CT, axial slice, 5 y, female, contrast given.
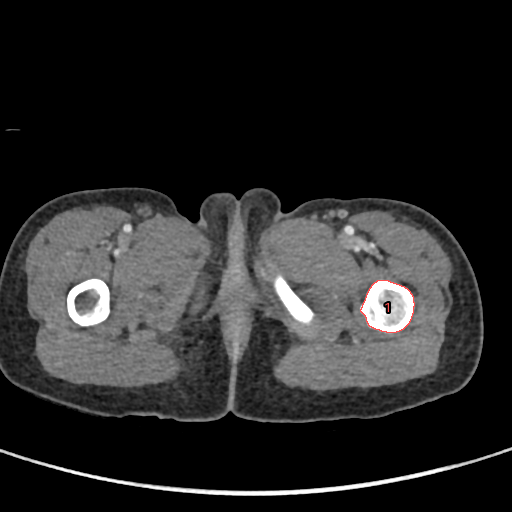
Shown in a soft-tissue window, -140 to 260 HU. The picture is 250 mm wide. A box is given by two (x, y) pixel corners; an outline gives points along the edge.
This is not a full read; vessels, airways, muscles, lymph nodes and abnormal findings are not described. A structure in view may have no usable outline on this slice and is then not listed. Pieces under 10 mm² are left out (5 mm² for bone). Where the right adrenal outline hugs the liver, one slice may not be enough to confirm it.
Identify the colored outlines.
1: left proximal femur
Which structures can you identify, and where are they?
[{"structure": "left proximal femur", "location": ["(360, 280)-(414, 332)"]},
{"structure": "other bones", "location": ["(68, 279)-(109, 325)", "outline (278, 278) (281, 278) (311, 311) (311, 318) (307, 322) (300, 321) (294, 317) (280, 298) (276, 290) (276, 280)"]},
{"structure": "skin surface", "location": ["outline (100, 188) (154, 190) (185, 212) (193, 212) (215, 194) (254, 189) (266, 190) (285, 204) (294, 206) (323, 198) (366, 197) (398, 200) (417, 206) (449, 230) (475, 275) (483, 314) (483, 342) (477, 367) (460, 389) (417, 407) (382, 417) (303, 424) (266, 423) (237, 417) (197, 423) (150, 417) (97, 417) (34, 397) (1, 377) (1, 258) (18, 230) (38, 208) (65, 194)"]}]